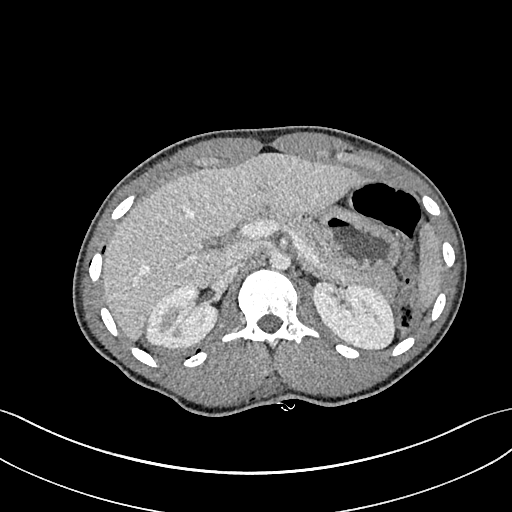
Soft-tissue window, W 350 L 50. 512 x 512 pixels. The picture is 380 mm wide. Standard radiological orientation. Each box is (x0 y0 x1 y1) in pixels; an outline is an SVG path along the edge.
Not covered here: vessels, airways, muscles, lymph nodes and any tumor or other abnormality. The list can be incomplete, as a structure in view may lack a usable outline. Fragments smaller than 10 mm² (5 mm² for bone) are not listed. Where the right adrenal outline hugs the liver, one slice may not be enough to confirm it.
Axial CT, boy, 15 years old, with contrast.
Anatomy:
Spinal canal at outline M266 314L275 315L280 319L281 323L276 331L269 332L260 328L258 324L259 319Z. Liver at outline M266 153L286 154L348 168L369 179L354 185L315 213L262 209L229 231L207 238L201 246L203 251L224 249L223 267L219 274L206 284L186 282L165 292L150 308L139 338L134 341L128 338L112 315L103 284L104 256L116 228L139 203L171 180L198 170L233 166Z. Spleen: outline M423 226H430L436 236L439 247L441 266L437 292L433 301L427 307L422 304L419 293L421 273L420 233Z. Stomach: outline M333 206L345 208L390 230L399 246V257L395 265L385 270H368L354 267L341 260L326 240L319 219V213L322 210Z. Pancreas at outline M268 212L296 214L311 220L334 255L346 266L366 272L394 271L397 278V288L392 303L380 290L371 285L363 283L344 285L333 280L316 256L292 229L275 219L263 217Z. Large intestine: outline M374 181L392 184L411 192L418 199L423 212L417 227L414 247L417 268L416 293L422 318L418 327L400 340L396 332L394 312V302L399 290L398 266L402 256L400 239L391 228L353 210L348 204L351 190Z. Right kidney at outline M186 284L193 285L199 290L195 302L197 305L206 303L218 311L214 325L202 339L188 347L165 348L151 344L146 338V324L151 310L169 291Z. The left kidney is at outline M321 281L330 282L341 289L351 285H364L378 291L387 301L393 314L394 334L390 343L381 349L371 350L351 345L338 336L322 321L313 300L314 287Z. Skeleton: outline M96 254H99L101 256L102 265L99 276L97 279L93 280L89 274V267L93 257Z; outline M103 308H105L110 313L114 321L117 331L116 335H114L103 322L101 316V310Z; outline M130 196L133 197V200L128 210L120 217L114 219L112 217L113 211L121 202Z; outline M132 348H137L147 353L155 362V366H150L140 361L132 353Z; outline M200 352H203L206 355L205 359L201 363L191 367L184 364L186 360Z; outline M260 270L277 272L289 280L297 296L296 317L303 325L315 331L318 335L316 337L304 335L298 343L294 339L281 337L272 341L267 339L259 341L242 336L228 341L222 340L225 335L238 332L246 326L238 296L246 278Z with a hole M265 313H274L283 320L281 327L273 334L262 331L256 324V321Z; outline M337 345H345L355 350L358 353V355L354 358L346 357L336 349Z; outline M410 337L413 338L414 341L412 345L400 354L393 355L392 352L394 348L400 342Z; outline M424 196H427L436 203L439 208L438 214H432L426 209L422 200Z; outline M440 294H443L445 296V303L440 314L435 319H432V310L435 301Z; outline M446 242L451 246L454 252L453 263L449 266L443 257L442 251V247Z. Outer skin contour at outline M281 126H322L348 132L388 148L422 172L446 201L461 234L465 251L461 301L451 324L434 348L397 381L373 395L342 405L295 400L259 405L229 415L194 413L132 380L87 340L76 318L72 294L80 248L94 216L112 189L155 153L207 132Z.